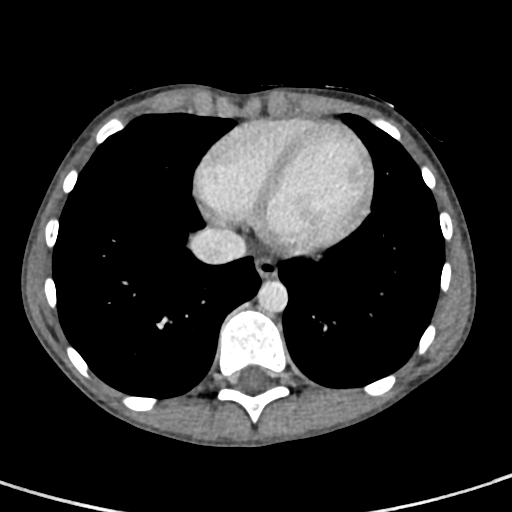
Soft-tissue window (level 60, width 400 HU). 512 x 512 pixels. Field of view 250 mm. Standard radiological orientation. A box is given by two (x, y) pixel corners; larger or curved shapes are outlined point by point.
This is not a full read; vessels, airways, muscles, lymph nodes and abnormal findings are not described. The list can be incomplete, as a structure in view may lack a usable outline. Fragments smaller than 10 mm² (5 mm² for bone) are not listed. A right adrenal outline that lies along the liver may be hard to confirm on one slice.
Axial CT, boy, 9 years old, contrast given.
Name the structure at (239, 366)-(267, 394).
Spinal canal.
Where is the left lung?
Outline (345, 114) (366, 120) (397, 141) (419, 169) (421, 179) (435, 201) (443, 237) (443, 264) (429, 322) (406, 361) (394, 371) (364, 385) (330, 387) (311, 379) (290, 354) (282, 322) (290, 296) (278, 268) (287, 260) (323, 264) (372, 212) (376, 177) (374, 162) (359, 135) (343, 120).
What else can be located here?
- Right lung: outline (147, 114) (190, 114) (233, 121) (233, 125) (205, 150) (193, 170) (191, 199) (203, 224) (187, 231) (183, 246) (195, 259) (208, 266) (222, 266) (250, 257) (259, 277) (255, 293) (228, 312) (219, 325) (215, 352) (205, 374) (184, 393) (169, 397) (121, 391) (90, 368) (62, 328) (52, 271) (60, 217) (80, 173) (107, 138) with a hole (164, 314) (174, 322) (159, 330) (154, 324)
- Heart: outline (276, 117) (325, 118) (342, 123) (367, 152) (373, 170) (372, 196) (366, 215) (332, 244) (285, 258) (272, 254) (252, 234) (209, 222) (193, 190) (196, 170) (219, 140) (247, 122)
- Esophagus: (256, 258)-(277, 278)
- Skeleton: (45, 220)-(57, 246); (45, 279)-(55, 306); (63, 171)-(76, 192); (67, 348)-(87, 376); (96, 119)-(122, 142); (124, 397)-(155, 410); outline (279, 386) (286, 388) (288, 393) (284, 396) (269, 401) (262, 408) (255, 421) (251, 418) (248, 411) (239, 402) (232, 399) (221, 400) (218, 397) (220, 391) (223, 389) (236, 390) (247, 396) (255, 397); outline (248, 310) (263, 314) (276, 327) (282, 343) (285, 364) (280, 371) (274, 371) (256, 363) (248, 363) (231, 374) (224, 375) (220, 368) (221, 333) (231, 318); (365, 376)-(394, 395); (375, 120)-(399, 138); (419, 326)-(434, 353); (422, 167)-(435, 187); (440, 213)-(452, 239); (441, 264)-(450, 290)
- Outer skin contour: outline (176, 83) (200, 84) (236, 92) (277, 85) (345, 88) (386, 102) (424, 137) (443, 168) (461, 208) (475, 266) (473, 319) (465, 341) (447, 365) (389, 407) (358, 423) (313, 437) (255, 447) (198, 445) (146, 431) (103, 409) (70, 380) (39, 341) (24, 309) (21, 276) (30, 230) (58, 168) (88, 124) (119, 99)